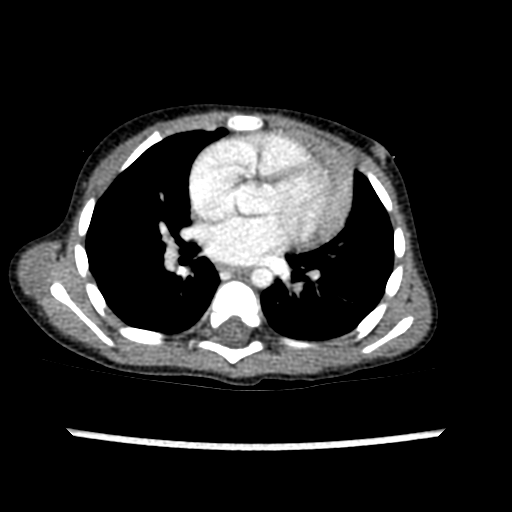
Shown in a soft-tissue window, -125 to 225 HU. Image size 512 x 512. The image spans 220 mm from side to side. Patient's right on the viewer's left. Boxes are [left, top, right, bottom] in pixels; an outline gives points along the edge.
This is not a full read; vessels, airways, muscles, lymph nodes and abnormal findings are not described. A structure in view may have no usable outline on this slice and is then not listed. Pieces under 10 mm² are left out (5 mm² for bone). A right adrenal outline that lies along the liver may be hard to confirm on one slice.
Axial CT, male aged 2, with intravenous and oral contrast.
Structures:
Right lung: outline 218,129 223,134 203,147 191,164 187,180 189,221 177,230 181,239 196,246 196,256 207,259 214,267 219,278 215,291 200,317 185,329 166,332 130,325 108,305 90,270 86,237 94,208 113,181 153,145 182,132 with a hole 161,221 180,248 179,262 189,270 184,277 169,272 163,265 165,245 159,232
Heart: outline 246,133 277,134 304,146 325,173 328,199 321,222 310,237 269,259 235,264 216,259 202,247 192,213 190,176 194,162 204,149 224,138
Spinal canal: [220, 319, 249, 346]
Esophagus: [232, 268, 251, 281]
Left lung: outline 357,176 362,176 369,183 391,227 393,254 383,292 374,306 343,333 329,337 283,333 268,320 262,307 262,295 268,289 282,287 290,299 300,300 306,286 311,285 316,295 322,296 321,270 294,265 289,260 317,250 344,229 353,213
Thymus: outline 319,144 329,148 345,162 351,178 351,196 345,217 337,231 331,237 321,242 318,242 316,237 322,228 330,203 331,180 325,164 315,149
Skeleton: outline 56,282 64,288 69,298 82,313 112,342 111,345 103,341 71,308 56,299 52,295 50,288; [75, 245, 87, 276]; [78, 199, 94, 235]; [86, 284, 104, 315]; [120, 328, 160, 344]; outline 155,132 157,132 161,138 147,147 126,167 122,168 122,166 131,154; outline 205,341 216,343 230,349 246,348 251,343 256,341 260,343 261,349 245,355 232,363 217,352 201,347 200,343; [211, 281, 259, 327]; [228, 116, 261, 129]; [285, 340, 307, 347]; [357, 304, 385, 337]; outline 410,316 412,318 412,321 403,332 389,339 369,352 363,351 367,346 373,344 384,337 404,318; [368, 173, 391, 210]; [386, 266, 402, 296]; [394, 228, 405, 256]
Outer skin contour: outline 188,104 266,106 306,112 356,130 389,153 405,186 419,248 436,301 434,330 418,351 400,361 340,377 238,387 204,379 139,375 104,367 69,351 35,323 19,303 11,286 10,267 15,255 59,222 84,163 109,133 142,114